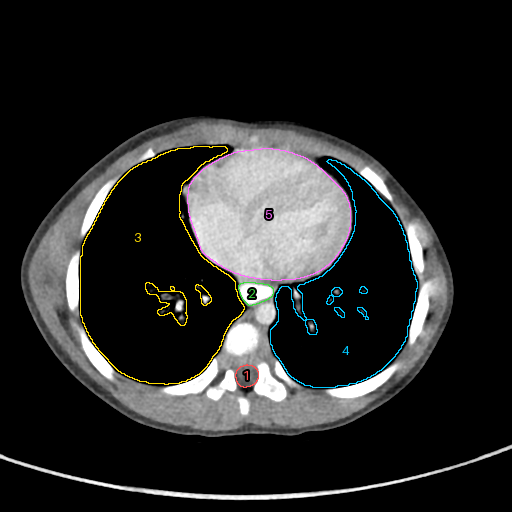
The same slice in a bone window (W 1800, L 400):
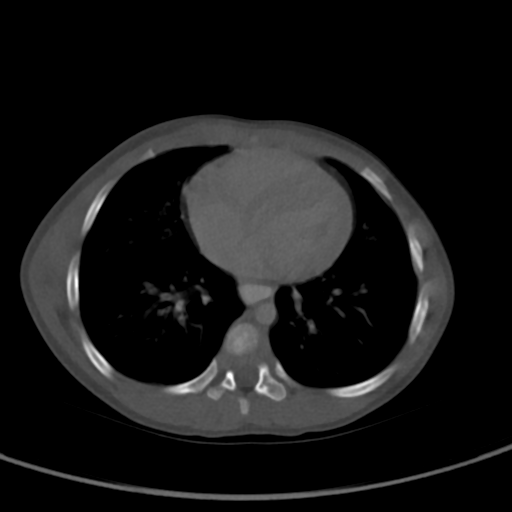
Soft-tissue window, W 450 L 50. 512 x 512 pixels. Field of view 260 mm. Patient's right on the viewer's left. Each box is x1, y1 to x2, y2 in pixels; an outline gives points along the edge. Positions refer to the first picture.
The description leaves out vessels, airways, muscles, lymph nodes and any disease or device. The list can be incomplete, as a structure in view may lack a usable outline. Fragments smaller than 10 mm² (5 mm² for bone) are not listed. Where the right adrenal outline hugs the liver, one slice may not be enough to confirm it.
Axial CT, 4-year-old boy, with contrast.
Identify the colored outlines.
1: spinal canal
2: esophagus
3: right lung
4: left lung
5: heart
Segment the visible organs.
- Spinal canal: x1=235 y1=364 x2=258 y2=387
- Right lung: outline [193, 146, 225, 146, 227, 151, 206, 161, 182, 184, 179, 216, 200, 254, 235, 281, 244, 309, 231, 322, 219, 349, 199, 374, 179, 383, 148, 383, 118, 371, 86, 331, 80, 315, 82, 245, 104, 201, 130, 169, 170, 150] with a hole [147, 282, 159, 291, 183, 294, 187, 316, 183, 325, 171, 312, 163, 315, 157, 312, 169, 304, 161, 302, 156, 294, 148, 293, 145, 288] with a hole [197, 284, 211, 298, 205, 305, 195, 288]; about 64.3 cm² on this slice
- Left lung: outline [328, 159, 344, 164, 364, 179, 393, 211, 405, 235, 417, 288, 405, 341, 381, 370, 348, 385, 312, 387, 287, 373, 270, 344, 270, 329, 278, 320, 275, 297, 281, 286, 291, 289, 295, 311, 304, 320, 306, 318, 302, 311, 302, 294, 297, 286, 328, 270, 346, 247, 354, 230, 356, 211, 352, 192, 344, 177, 326, 161] with a hole [307, 319, 314, 321, 315, 334, 307, 331]; about 46.3 cm² on this slice
- Heart: outline [261, 148, 285, 150, 307, 158, 321, 168, 347, 197, 350, 207, 347, 238, 335, 258, 313, 274, 281, 280, 248, 277, 222, 267, 200, 249, 188, 212, 189, 184, 203, 168, 219, 158, 237, 151]; about 44.4 cm² on this slice
- Esophagus: x1=238 y1=282 x2=273 y2=305; about 1.7 cm² on this slice
- Skeleton: x1=66 y1=254 x2=78 y2=309; outline [81, 331, 110, 366, 112, 370, 111, 378, 108, 378, 102, 374, 90, 361, 82, 346, 80, 335]; outline [109, 182, 112, 183, 107, 190, 105, 197, 95, 214, 91, 224, 83, 234, 81, 230, 86, 212, 97, 193]; outline [214, 359, 217, 362, 217, 372, 202, 390, 196, 393, 188, 393, 182, 395, 169, 394, 164, 391, 165, 388, 183, 384, 198, 377, 208, 368]; outline [228, 370, 231, 370, 234, 374, 234, 380, 236, 383, 235, 389, 232, 391, 226, 389, 216, 400, 208, 397, 206, 394, 207, 391, 210, 388, 217, 388, 224, 379, 225, 374]; x1=225 y1=324 x2=258 y2=355; x1=238 y1=398 x2=249 y2=414; outline [261, 363, 265, 363, 269, 369, 270, 375, 283, 385, 286, 395, 280, 401, 273, 400, 255, 391, 254, 387, 258, 380, 258, 365]; x1=275 y1=362 x2=291 y2=383; outline [394, 365, 397, 366, 396, 368, 385, 381, 371, 391, 361, 396, 353, 398, 341, 398, 332, 395, 328, 391, 364, 382]; outline [366, 167, 369, 168, 382, 180, 388, 193, 391, 196, 391, 199, 384, 195, 361, 173, 361, 171]; outline [410, 225, 415, 226, 417, 239, 421, 245, 421, 255, 423, 262, 423, 270, 421, 272, 418, 271, 415, 267, 410, 250, 407, 229]; outline [427, 282, 429, 282, 433, 286, 433, 289, 427, 297, 428, 308, 422, 324, 422, 329, 420, 333, 416, 336, 414, 341, 411, 343, 410, 330, 414, 312, 422, 286]
- Outer skin contour: outline [205, 115, 297, 122, 353, 142, 378, 159, 396, 178, 423, 211, 443, 247, 452, 275, 453, 300, 435, 347, 420, 370, 400, 391, 345, 425, 291, 436, 228, 437, 184, 435, 149, 427, 122, 414, 84, 386, 53, 353, 32, 318, 21, 285, 22, 261, 32, 236, 56, 202, 95, 163, 132, 136, 164, 122]